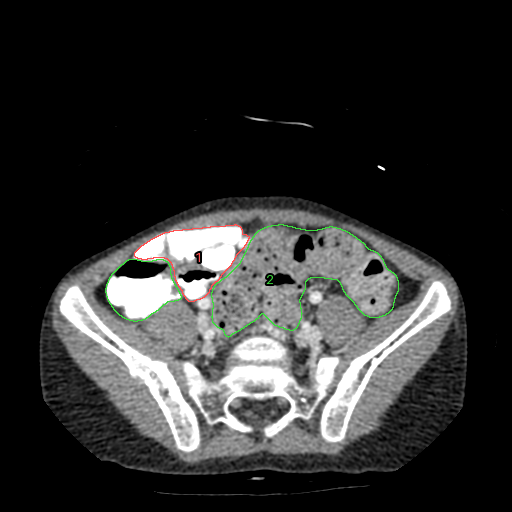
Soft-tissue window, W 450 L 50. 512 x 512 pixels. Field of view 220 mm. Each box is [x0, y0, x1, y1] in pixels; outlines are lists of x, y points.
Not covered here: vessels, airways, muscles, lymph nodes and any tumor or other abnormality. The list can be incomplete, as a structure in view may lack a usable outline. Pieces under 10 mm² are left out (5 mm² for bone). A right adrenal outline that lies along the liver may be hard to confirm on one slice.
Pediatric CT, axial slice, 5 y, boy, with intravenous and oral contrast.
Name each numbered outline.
1: small bowel
2: large bowel
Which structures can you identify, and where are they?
Large bowel: outline 128,259 142,261 163,259 167,261 171,269 171,277 181,298 168,301 142,320 133,321 119,315 109,303 105,288 111,274; outline 278,224 306,230 329,226 340,228 377,252 398,280 392,309 385,315 369,317 357,308 336,279 311,277 305,282 299,300 302,313 295,329 274,325 262,313 226,336 212,322 212,289 240,262 258,230
Small bowel: outline 234,224 240,226 242,233 249,236 246,244 209,292 194,301 188,301 183,295 175,280 172,265 166,258 141,259 134,256 134,252 141,245 164,232
Bone: outline 72,286 79,288 93,312 120,339 141,354 167,365 183,399 195,415 199,434 196,448 185,451 177,446 161,408 143,380 132,376 121,358 82,332 61,312 61,300; outline 186,362 193,365 198,371 201,379 209,388 209,392 206,388 198,395 201,408 207,414 207,416 204,414 189,393 190,386 187,383 188,380 183,367 183,365; outline 240,365 276,366 281,368 293,379 295,385 301,389 301,391 297,389 293,383 286,386 286,392 295,402 295,411 307,416 313,409 309,416 307,418 300,415 294,417 276,433 268,436 265,429 290,411 292,406 290,402 280,395 265,395 263,397 242,395 236,396 227,405 227,411 241,424 249,427 249,431 240,431 230,427 223,421 215,421 226,416 224,404 230,395 227,393 230,389 224,383 221,384 220,381 228,375 232,368; outline 255,337 268,338 277,342 285,350 281,359 273,359 270,361 267,359 262,361 254,361 252,359 241,359 234,352 235,349 244,341; outline 324,357 336,357 338,359 338,362 333,370 332,379 325,389 325,394 316,402 319,395 316,389 318,382 315,378 317,364 320,359; outline 435,281 444,286 450,300 450,308 402,342 376,366 352,410 344,436 338,441 328,441 321,431 322,413 350,363 380,344 400,327 416,310
Body surface (skin): outline 268,195 299,197 334,208 428,253 447,268 460,290 467,328 465,390 456,413 428,444 401,465 364,474 173,476 131,469 100,457 67,428 42,390 39,335 44,309 54,287 71,268 87,257 180,211 218,198